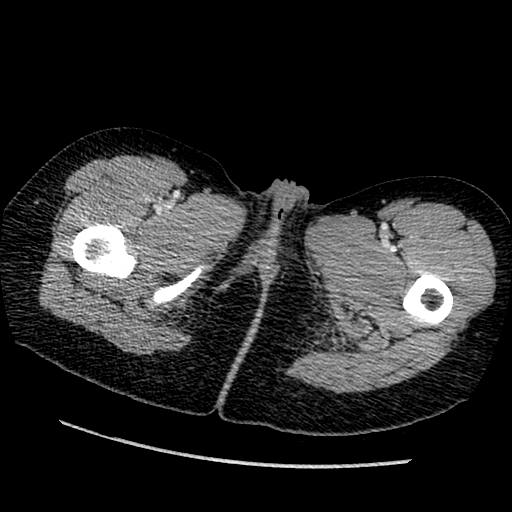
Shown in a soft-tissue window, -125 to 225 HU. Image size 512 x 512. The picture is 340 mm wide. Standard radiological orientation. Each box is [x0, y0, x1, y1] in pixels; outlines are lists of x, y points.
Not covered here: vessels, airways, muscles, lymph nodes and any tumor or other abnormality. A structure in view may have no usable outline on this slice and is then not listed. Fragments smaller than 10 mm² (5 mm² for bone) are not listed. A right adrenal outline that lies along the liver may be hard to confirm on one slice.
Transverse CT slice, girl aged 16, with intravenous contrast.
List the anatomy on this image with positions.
- Right proximal femur: [73, 226, 133, 276]
- Left proximal femur: [403, 275, 452, 322]
- Other bones: outline 198,268 200,271 198,275 185,289 174,297 161,302 157,302 154,299 154,295 158,290 161,288 172,286 180,282
- Skin surface: outline 120,126 152,130 191,146 212,157 236,184 249,190 286,180 304,188 316,201 329,202 389,180 445,176 467,182 487,194 510,219 510,296 491,354 471,392 441,415 407,427 348,437 308,437 265,427 237,425 214,415 187,415 144,405 67,373 19,343 1,296 1,215 23,185 60,150 83,136